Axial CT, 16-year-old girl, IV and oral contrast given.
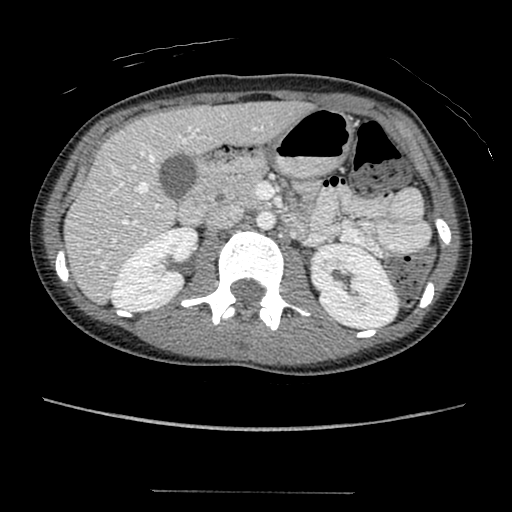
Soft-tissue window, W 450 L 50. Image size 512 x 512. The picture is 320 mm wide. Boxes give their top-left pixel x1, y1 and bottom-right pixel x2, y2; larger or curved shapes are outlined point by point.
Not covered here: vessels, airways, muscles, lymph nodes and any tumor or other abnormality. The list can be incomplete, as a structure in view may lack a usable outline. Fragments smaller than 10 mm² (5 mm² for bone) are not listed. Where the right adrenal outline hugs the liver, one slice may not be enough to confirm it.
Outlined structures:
- Liver: outline [269, 101, 299, 101, 314, 107, 265, 141, 224, 141, 197, 151, 168, 153, 157, 165, 155, 183, 159, 192, 174, 204, 173, 224, 142, 243, 121, 263, 113, 276, 105, 303, 97, 304, 90, 300, 72, 273, 63, 228, 68, 210, 102, 145, 123, 127, 153, 114, 205, 105]
- Right kidney: outline [179, 227, 189, 227, 197, 232, 197, 241, 188, 257, 180, 261, 169, 260, 164, 264, 167, 269, 183, 275, 184, 282, 180, 290, 170, 301, 150, 310, 127, 311, 116, 307, 110, 295, 123, 264, 153, 238]
- Gallbladder: outline [176, 152, 186, 152, 194, 157, 197, 167, 197, 179, 186, 195, 175, 201, 168, 198, 160, 189, 158, 184, 158, 170, 161, 163, 169, 155]
- Duodenum: outline [199, 185, 204, 185, 207, 188, 207, 213, 200, 223, 196, 225, 183, 225, 177, 219, 178, 208, 181, 202, 196, 186]; outline [223, 143, 250, 143, 260, 146, 265, 152, 265, 162, 263, 166, 252, 171, 228, 174, 200, 173, 197, 164, 199, 153, 211, 146]
- Pancreas: outline [263, 168, 265, 168, 265, 173, 253, 185, 253, 195, 259, 200, 268, 202, 271, 206, 269, 209, 256, 210, 236, 204, 212, 203, 210, 201, 209, 186, 204, 182, 203, 178, 257, 172]
- Spinal canal: outline [243, 278, 251, 278, 261, 284, 263, 292, 259, 298, 254, 301, 247, 302, 242, 301, 236, 297, 232, 291, 232, 285, 236, 281]
- Stomach: outline [322, 108, 344, 114, 351, 124, 352, 140, 346, 159, 335, 170, 318, 177, 291, 178, 281, 175, 268, 160, 269, 145, 302, 116]
- Small intestine: outline [334, 175, 340, 176, 347, 189, 361, 198, 371, 198, 388, 191, 395, 193, 407, 187, 417, 188, 423, 197, 424, 218, 431, 231, 429, 243, 422, 249, 379, 257, 340, 239, 313, 247, 295, 240, 280, 217, 289, 205, 286, 191, 290, 182]
- Left kidney: outline [330, 243, 356, 246, 380, 264, 398, 300, 397, 312, 391, 321, 374, 328, 351, 327, 335, 320, 322, 307, 319, 301, 321, 291, 311, 280, 310, 262, 317, 248]
- Large intestine: outline [369, 118, 377, 120, 383, 126, 391, 140, 403, 153, 411, 170, 411, 178, 402, 187, 387, 189, 373, 195, 359, 195, 351, 190, 346, 177, 356, 127, 360, 122]; outline [429, 246, 432, 246, 435, 249, 433, 263, 416, 301, 411, 307, 405, 309, 401, 304, 398, 292, 384, 266, 384, 259, 388, 256, 408, 255, 419, 252, 425, 250]
- Skeleton: outline [60, 252, 63, 253, 65, 266, 68, 271, 67, 280, 65, 281, 59, 276, 56, 270, 56, 259]; x1=117 y1=310 x2=131 y2=316; outline [239, 231, 253, 231, 265, 236, 282, 256, 283, 269, 278, 293, 288, 305, 282, 308, 279, 323, 274, 330, 267, 326, 259, 315, 262, 307, 260, 302, 267, 289, 252, 277, 243, 277, 230, 284, 230, 291, 235, 298, 230, 306, 234, 312, 227, 318, 221, 316, 217, 324, 212, 321, 212, 309, 207, 302, 187, 307, 181, 304, 183, 300, 203, 297, 217, 289, 220, 252]; x1=292 y1=306 x2=309 y2=315; x1=357 y1=329 x2=375 y2=337; x1=420 y1=283 x2=433 y2=307; x1=436 y1=219 x2=450 y2=243
- Outer skin contour: outline [212, 74, 316, 74, 342, 78, 389, 94, 420, 119, 449, 164, 463, 194, 471, 226, 471, 257, 465, 281, 454, 303, 419, 341, 377, 363, 328, 375, 281, 375, 235, 365, 179, 365, 139, 357, 106, 345, 76, 326, 56, 305, 36, 271, 30, 246, 30, 223, 40, 188, 62, 149, 92, 117, 112, 104, 151, 88]